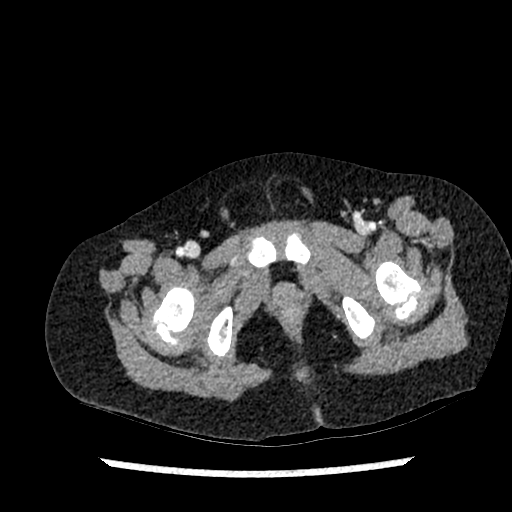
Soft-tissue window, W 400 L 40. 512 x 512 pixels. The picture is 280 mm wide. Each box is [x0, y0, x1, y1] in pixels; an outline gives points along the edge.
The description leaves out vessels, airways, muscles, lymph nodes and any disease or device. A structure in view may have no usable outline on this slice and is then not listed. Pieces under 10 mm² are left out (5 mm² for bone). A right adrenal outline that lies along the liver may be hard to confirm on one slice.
Axial CT, boy aged 4, contrast-enhanced.
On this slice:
Right proximal femur at [153, 285, 193, 345]. The prostate is at [273, 281, 296, 303]. Rectum: [280, 304, 302, 326]. Left proximal femur: outline 385,262 391,262 397,265 407,277 416,281 420,287 419,291 412,290 408,293 408,298 411,296 415,298 417,307 412,314 402,319 398,318 396,309 405,304 408,300 406,299 404,301 391,304 383,298 378,288 376,271. The other bones are at [207, 307, 232, 356]; [248, 237, 276, 267]; [285, 234, 310, 263]; outline 345,297 350,297 357,302 374,320 374,326 371,333 364,338 358,336 348,323 342,305 342,301. The skin surface is at outline 282,152 311,154 389,172 440,178 462,189 484,210 510,247 510,298 493,349 473,386 458,395 381,423 351,429 322,429 259,441 181,433 91,407 69,394 56,376 48,356 45,320 52,288 70,253 91,236 211,170 241,159.